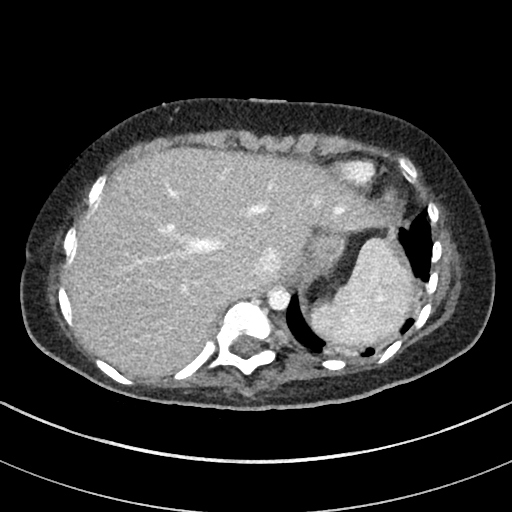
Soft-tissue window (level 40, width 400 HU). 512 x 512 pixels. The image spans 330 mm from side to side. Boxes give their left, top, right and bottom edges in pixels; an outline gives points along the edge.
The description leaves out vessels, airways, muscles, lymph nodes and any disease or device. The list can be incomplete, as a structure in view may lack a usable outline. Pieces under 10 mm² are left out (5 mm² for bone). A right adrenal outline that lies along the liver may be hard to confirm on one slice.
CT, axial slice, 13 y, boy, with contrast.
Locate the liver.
Outline (178, 149) (266, 156) (309, 166) (357, 196) (382, 215) (385, 223) (358, 229) (316, 227) (306, 238) (299, 262) (291, 271) (235, 293) (226, 300) (199, 347) (185, 364) (165, 375) (143, 375) (112, 365) (82, 339) (74, 323) (67, 274) (76, 253) (80, 231) (97, 208) (111, 180) (135, 160).
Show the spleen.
Outline (372, 238) (378, 238) (387, 245) (411, 280) (412, 293) (407, 312) (393, 331) (376, 341) (352, 344) (329, 340) (312, 327) (310, 312) (315, 306) (330, 301) (348, 281) (360, 250).
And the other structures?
- Spinal canal: outline (245, 336) (255, 339) (257, 341) (258, 347) (255, 352) (251, 355) (243, 357) (236, 354) (233, 349) (233, 345) (238, 338)
- Left lung: outline (294, 297) (297, 299) (299, 309) (305, 322) (309, 328) (323, 342) (323, 345) (319, 351) (313, 351) (300, 342) (293, 334) (288, 325) (286, 313) (290, 302); outline (421, 213) (425, 214) (429, 223) (432, 242) (430, 267) (426, 279) (423, 279) (414, 273) (399, 240) (400, 232) (403, 229) (407, 229) (415, 217)
- Stomach: outline (324, 232) (332, 232) (341, 235) (345, 239) (343, 250) (338, 260) (329, 269) (317, 274) (309, 273) (302, 266) (304, 251) (313, 237)
- Heart: outline (340, 155) (369, 158) (392, 170) (406, 187) (407, 200) (402, 209) (392, 215) (382, 213) (332, 177) (323, 168) (323, 162) (327, 158)
- Bones: outline (61, 289) (63, 289) (68, 299) (71, 315) (70, 324) (64, 316) (60, 305) (59, 292); outline (71, 230) (75, 232) (76, 245) (75, 253) (70, 261) (69, 260) (71, 255) (67, 254) (66, 249) (64, 247) (64, 242) (67, 234); left=89, top=178, right=105, bottom=203; outline (98, 360) (112, 367) (130, 383) (122, 383) (109, 376) (98, 366); outline (207, 342) (211, 342) (213, 344) (213, 351) (204, 362) (190, 375) (181, 379) (177, 379) (175, 377) (176, 374) (192, 362) (201, 353); outline (240, 302) (253, 303) (263, 312) (269, 325) (269, 333) (264, 338) (259, 338) (249, 335) (244, 329) (241, 329) (239, 331) (240, 333) (227, 347) (228, 351) (245, 360) (267, 350) (274, 354) (270, 362) (256, 366) (248, 374) (232, 364) (219, 363) (211, 366) (220, 353) (217, 336) (224, 324) (224, 318) (228, 311); left=323, top=360, right=344, bottom=369; left=380, top=341, right=400, bottom=362; outline (401, 160) (412, 171) (415, 172) (414, 177) (402, 167) (400, 162); left=416, top=304, right=430, bottom=327; left=427, top=273, right=437, bottom=292; left=428, top=205, right=437, bottom=221; left=432, top=242, right=441, bottom=261
- Skin surface: outline (205, 97) (351, 104) (394, 114) (429, 133) (452, 156) (469, 182) (491, 238) (495, 289) (489, 317) (477, 340) (465, 352) (435, 371) (364, 399) (321, 407) (259, 412) (164, 405) (125, 397) (93, 384) (44, 353) (26, 330) (20, 303) (26, 238) (44, 196) (86, 147) (119, 122) (152, 106)